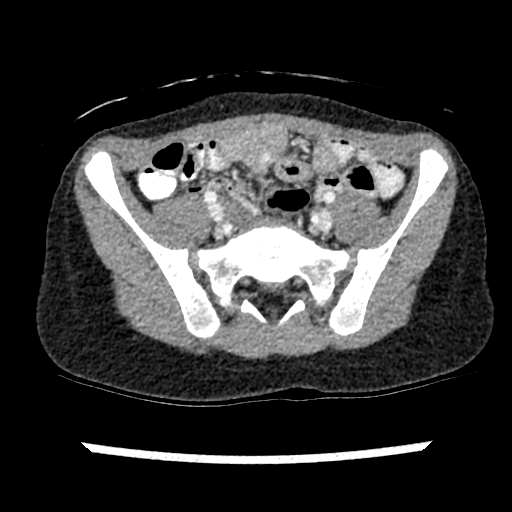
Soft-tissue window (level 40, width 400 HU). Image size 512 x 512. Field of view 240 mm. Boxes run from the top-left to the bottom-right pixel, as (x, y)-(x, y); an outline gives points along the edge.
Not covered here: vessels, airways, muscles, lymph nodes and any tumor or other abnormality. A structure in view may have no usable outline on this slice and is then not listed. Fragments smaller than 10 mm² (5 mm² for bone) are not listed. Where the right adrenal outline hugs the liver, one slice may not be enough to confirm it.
Transverse CT slice, 5-year-old female, contrast-enhanced.
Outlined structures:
Small intestine: outline (264, 121) (282, 126) (287, 132) (289, 145) (307, 154) (313, 152) (314, 142) (323, 136) (357, 142) (397, 164) (405, 174) (405, 184) (395, 196) (385, 200) (352, 190) (326, 190) (321, 202) (316, 204) (313, 185) (284, 183) (271, 174) (258, 180) (246, 164) (237, 160) (225, 175) (242, 185) (262, 214) (258, 219) (241, 225) (235, 225) (229, 219) (218, 193) (213, 189) (161, 201) (148, 201) (140, 193) (136, 184) (138, 170) (162, 144) (207, 139); 31.1 cm². Large intestine: (262, 185)-(312, 216); 3.0 cm². The bones are at outline (99, 152) (108, 155) (121, 198) (137, 225) (158, 244) (187, 252) (187, 262) (193, 277) (204, 291) (219, 322) (211, 335) (201, 337) (189, 330) (180, 304) (151, 252) (132, 227) (91, 183) (86, 174) (86, 166); outline (261, 227) (285, 227) (321, 248) (347, 254) (345, 266) (333, 275) (333, 288) (326, 299) (318, 301) (308, 283) (299, 275) (282, 281) (263, 281) (244, 275) (233, 284) (229, 301) (226, 304) (221, 302) (212, 288) (209, 275) (199, 265) (198, 253) (220, 248) (233, 238); (242, 301)-(261, 319); (284, 301)-(303, 319); outline (426, 150) (437, 152) (447, 168) (435, 190) (413, 215) (398, 238) (371, 291) (361, 326) (352, 333) (340, 334) (331, 326) (330, 316) (352, 278) (358, 262) (358, 253) (384, 244) (404, 220) (416, 193) (420, 156). The skin surface is at outline (238, 90) (294, 91) (326, 96) (377, 114) (422, 124) (455, 147) (474, 180) (482, 205) (494, 310) (490, 335) (471, 361) (445, 375) (382, 391) (325, 393) (293, 390) (227, 401) (189, 402) (149, 397) (94, 383) (68, 373) (49, 357) (38, 335) (36, 302) (48, 215) (56, 187) (70, 158) (100, 130) (153, 116) (206, 96).